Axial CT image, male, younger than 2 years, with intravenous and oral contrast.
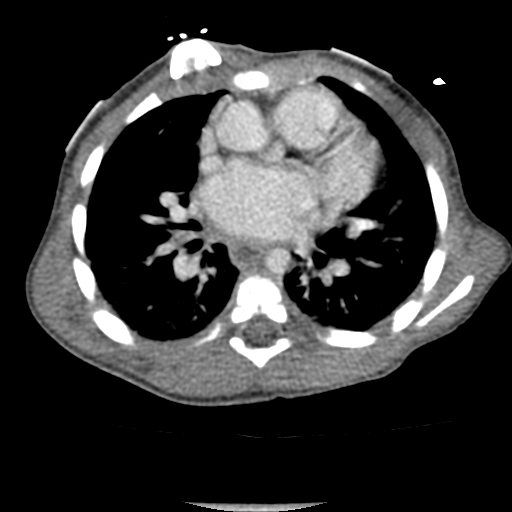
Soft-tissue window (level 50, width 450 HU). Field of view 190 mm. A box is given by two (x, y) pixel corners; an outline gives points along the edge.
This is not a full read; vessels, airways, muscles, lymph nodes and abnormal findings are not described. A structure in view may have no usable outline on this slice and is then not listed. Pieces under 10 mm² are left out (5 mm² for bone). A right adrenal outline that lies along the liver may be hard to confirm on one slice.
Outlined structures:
The right lung is at outline (213, 93) (219, 95) (195, 142) (197, 175) (194, 182) (187, 191) (167, 189) (159, 193) (157, 200) (166, 210) (166, 215) (143, 212) (138, 215) (146, 224) (164, 225) (169, 234) (142, 263) (150, 266) (159, 257) (170, 256) (173, 276) (177, 281) (197, 281) (193, 293) (196, 298) (218, 272) (206, 259) (215, 245) (225, 248) (227, 259) (237, 274) (225, 304) (201, 328) (182, 337) (149, 337) (123, 318) (98, 284) (92, 261) (86, 253) (90, 196) (105, 155) (130, 124) (171, 100). Heart: outline (312, 82) (320, 82) (331, 91) (379, 143) (381, 163) (373, 186) (334, 224) (298, 241) (261, 243) (232, 238) (217, 231) (200, 217) (192, 199) (192, 189) (199, 172) (200, 135) (210, 112) (221, 99) (231, 94). Esophagus: (230, 241)-(263, 269). Spinal canal at (246, 316)-(275, 344). Left lung at outline (323, 77) (334, 78) (367, 96) (390, 117) (421, 162) (435, 217) (433, 246) (417, 284) (389, 313) (362, 330) (320, 322) (299, 307) (284, 284) (287, 274) (296, 268) (303, 286) (314, 280) (330, 286) (335, 278) (346, 276) (351, 265) (346, 258) (330, 255) (321, 248) (318, 245) (320, 238) (336, 228) (354, 240) (379, 226) (375, 220) (353, 215) (352, 212) (382, 184) (385, 164) (382, 148) (365, 122) (321, 81). Skeleton: (71, 205)-(85, 251); (73, 259)-(94, 299); (80, 147)-(102, 184); outline (101, 310) (107, 311) (118, 318) (123, 323) (130, 337) (130, 343) (125, 344) (116, 341) (103, 332) (94, 320) (94, 314); (127, 93)-(161, 121); (210, 327)-(218, 337); outline (233, 337) (239, 338) (243, 342) (244, 346) (248, 349) (266, 349) (273, 346) (278, 340) (282, 338) (287, 339) (289, 345) (279, 353) (270, 357) (261, 367) (259, 367) (246, 356) (238, 352) (230, 344) (230, 340); (231, 279)-(286, 322); (233, 71)-(270, 89); (327, 330)-(374, 347); (393, 301)-(422, 331); outline (468, 275) (473, 277) (473, 281) (469, 291) (465, 295) (437, 313) (424, 325) (417, 325) (417, 323) (422, 318) (438, 306); (424, 250)-(445, 292); outline (430, 166) (435, 171) (443, 186) (447, 202) (447, 222) (445, 230) (443, 232) (440, 228) (437, 219) (427, 174) (428, 168). Outer skin contour: outline (190, 37) (266, 50) (338, 50) (353, 54) (386, 72) (415, 97) (443, 129) (471, 206) (487, 223) (510, 238) (510, 271) (493, 286) (463, 323) (419, 349) (389, 373) (313, 395) (237, 405) (190, 405) (150, 393) (69, 352) (39, 324) (26, 292) (28, 269) (50, 214) (66, 148) (80, 123) (99, 102) (175, 43).